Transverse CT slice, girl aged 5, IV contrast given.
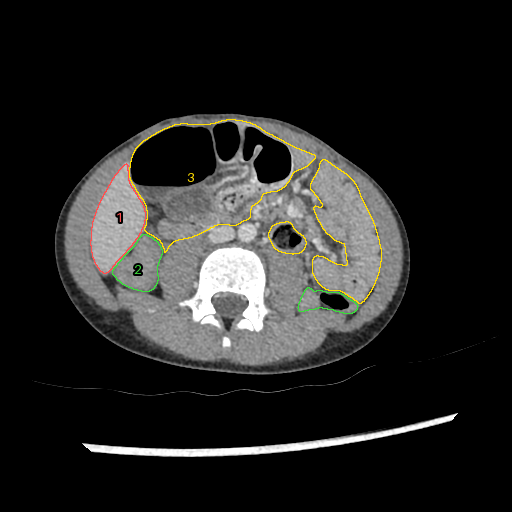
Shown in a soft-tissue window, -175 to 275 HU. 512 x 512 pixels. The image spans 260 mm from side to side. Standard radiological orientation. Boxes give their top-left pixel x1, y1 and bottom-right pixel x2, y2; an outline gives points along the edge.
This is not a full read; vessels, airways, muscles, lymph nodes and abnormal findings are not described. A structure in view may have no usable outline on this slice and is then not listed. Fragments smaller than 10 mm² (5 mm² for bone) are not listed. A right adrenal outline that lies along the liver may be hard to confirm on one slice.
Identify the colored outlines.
1: liver
2: large bowel
3: small bowel
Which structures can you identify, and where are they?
[{"structure": "liver", "location": ["outline [126, 163, 128, 179, 143, 204, 145, 220, 141, 232, 132, 245, 108, 272, 103, 273, 92, 257, 90, 245, 92, 221, 112, 178]"], "area": "area 9.6 cm²"},
{"structure": "small bowel", "location": ["outline [226, 119, 255, 124, 314, 154, 315, 158, 295, 171, 284, 187, 264, 193, 251, 207, 248, 219, 236, 225, 218, 224, 192, 237, 176, 240, 164, 252, 160, 241, 144, 230, 146, 206, 129, 177, 132, 154, 143, 140, 174, 124, 209, 124]", "x1=268 y1=221 x2=306 y2=254", "outline [322, 159, 354, 181, 379, 239, 379, 272, 371, 291, 361, 303, 339, 290, 325, 289, 312, 273, 312, 259, 316, 255, 337, 264, 347, 263, 344, 244, 325, 232, 313, 209, 315, 205, 322, 205, 310, 189]"], "area": "area 57.9 cm²"},
{"structure": "large bowel", "location": ["x1=112 y1=234 x2=162 y2=291", "x1=297 y1=287 x2=358 y2=313"], "area": "area 7.8 cm²"},
{"structure": "bone", "location": ["outline [232, 247, 253, 252, 263, 268, 265, 276, 263, 305, 267, 312, 258, 331, 237, 326, 245, 318, 242, 314, 249, 303, 243, 294, 219, 291, 210, 298, 215, 310, 212, 315, 217, 320, 218, 327, 194, 320, 192, 309, 188, 305, 180, 304, 195, 296, 200, 271, 206, 258, 218, 249]", "x1=223 y1=337 x2=230 y2=346"]},
{"structure": "body surface (skin)", "location": ["outline [204, 116, 269, 119, 296, 126, 363, 170, 394, 205, 408, 241, 407, 283, 389, 321, 357, 351, 319, 367, 288, 373, 242, 374, 182, 367, 145, 357, 112, 342, 84, 318, 70, 299, 58, 271, 55, 237, 60, 213, 75, 186, 116, 147, 163, 126]"]}]